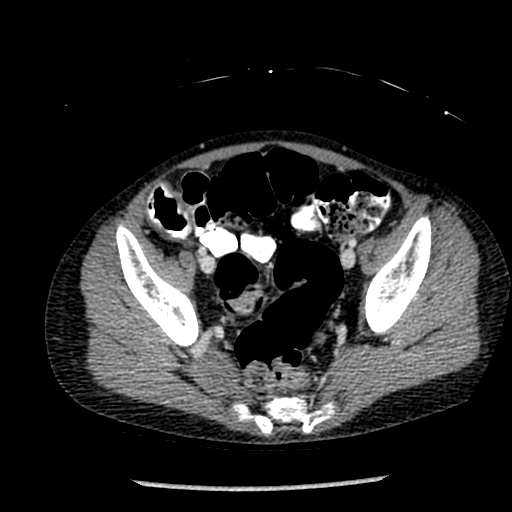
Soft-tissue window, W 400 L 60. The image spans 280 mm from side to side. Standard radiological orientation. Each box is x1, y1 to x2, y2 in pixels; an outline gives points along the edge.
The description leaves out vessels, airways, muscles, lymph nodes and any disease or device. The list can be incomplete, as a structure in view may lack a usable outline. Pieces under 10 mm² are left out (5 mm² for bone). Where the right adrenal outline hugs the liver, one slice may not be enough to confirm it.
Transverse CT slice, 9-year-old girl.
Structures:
The large bowel is at x1=145 y1=180 x2=192 y2=241; outline [274, 146, 312, 156, 318, 163, 321, 177, 330, 172, 360, 170, 384, 182, 390, 190, 390, 199, 381, 221, 369, 231, 336, 241, 328, 235, 313, 199, 308, 197, 301, 207, 293, 209, 281, 205, 274, 215, 257, 219, 243, 231, 216, 225, 206, 204, 206, 192, 213, 174, 228, 158, 238, 153]; outline [293, 237, 314, 239, 332, 247, 341, 259, 344, 288, 321, 327, 325, 333, 323, 343, 311, 344, 305, 350, 299, 367, 280, 376, 267, 390, 255, 391, 242, 380, 233, 343, 240, 330, 260, 312, 249, 316, 229, 313, 218, 298, 212, 274, 216, 262, 225, 253, 238, 251, 245, 254, 260, 270, 260, 283, 267, 302, 278, 293, 272, 283, 274, 258, 280, 246]. Small bowel at outline [190, 169, 200, 170, 209, 177, 204, 193, 204, 202, 209, 219, 216, 227, 234, 235, 237, 240, 236, 248, 229, 249, 217, 257, 196, 237, 191, 212, 182, 201, 180, 195, 178, 185, 180, 177, 185, 171]; x1=240 y1=233 x2=275 y2=263; x1=290 y1=199 x2=320 y2=230. The rectum is at x1=273 y1=371 x2=311 y2=391. The bone is at outline [120, 226, 128, 230, 137, 240, 154, 272, 190, 301, 198, 323, 197, 337, 191, 344, 180, 345, 171, 339, 132, 293, 124, 277, 119, 256, 116, 233]; outline [238, 404, 244, 405, 247, 409, 248, 414, 251, 416, 266, 417, 272, 425, 271, 430, 268, 433, 263, 432, 253, 417, 240, 419, 240, 414, 234, 407]; outline [293, 397, 303, 400, 302, 404, 304, 406, 302, 410, 305, 414, 307, 415, 320, 410, 320, 416, 329, 417, 318, 422, 310, 431, 305, 432, 302, 429, 303, 422, 301, 420, 293, 417, 288, 421, 284, 421, 281, 418, 275, 418, 269, 413, 270, 408, 267, 407, 267, 405, 275, 398, 279, 399]; outline [420, 218, 427, 218, 430, 225, 430, 253, 424, 276, 415, 292, 416, 295, 399, 318, 386, 330, 376, 332, 370, 327, 365, 314, 367, 290, 376, 274, 398, 251]. Body surface (skin) at outline [255, 130, 297, 131, 329, 138, 374, 160, 437, 182, 460, 197, 484, 220, 510, 266, 510, 299, 485, 368, 461, 403, 409, 423, 364, 435, 296, 445, 251, 446, 177, 437, 120, 423, 82, 407, 61, 386, 46, 350, 46, 301, 58, 263, 83, 225, 112, 197, 175, 154, 211, 138].